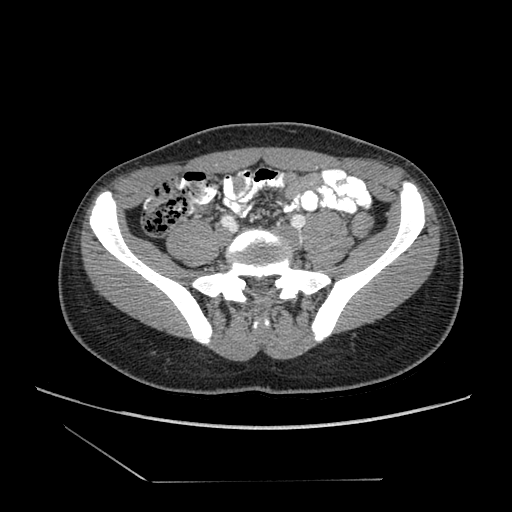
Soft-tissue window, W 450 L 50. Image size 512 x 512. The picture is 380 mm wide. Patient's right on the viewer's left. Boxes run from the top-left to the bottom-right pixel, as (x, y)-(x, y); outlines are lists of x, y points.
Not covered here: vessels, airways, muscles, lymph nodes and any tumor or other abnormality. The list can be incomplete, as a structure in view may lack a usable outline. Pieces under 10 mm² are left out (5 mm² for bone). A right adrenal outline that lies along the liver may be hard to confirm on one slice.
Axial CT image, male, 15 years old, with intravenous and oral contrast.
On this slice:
- Small intestine: outline (254, 166) (267, 166) (298, 175) (338, 168) (365, 182) (372, 205) (367, 208) (358, 207) (351, 213) (321, 207) (285, 214) (275, 203) (277, 190) (267, 189) (257, 194) (250, 211) (240, 219) (222, 203) (223, 177); 30.6 cm²
- Large intestine: outline (185, 170) (210, 172) (217, 181) (217, 190) (214, 196) (162, 237) (149, 235) (140, 224) (140, 213) (145, 199) (156, 186); outline (361, 210) (371, 214) (374, 219) (374, 222) (372, 228) (367, 234) (361, 238) (358, 238) (350, 230) (350, 221) (353, 215); 21.2 cm²
- Bones: outline (104, 192) (109, 192) (115, 203) (118, 227) (128, 249) (148, 267) (183, 286) (195, 300) (211, 327) (211, 335) (207, 343) (199, 341) (192, 335) (185, 318) (165, 293) (110, 253) (94, 233) (89, 223) (91, 211) (97, 198); outline (285, 259) (287, 259) (288, 266) (291, 269) (325, 274) (330, 280) (329, 283) (309, 294) (299, 290) (295, 297) (282, 298) (280, 294) (283, 289) (275, 285) (275, 281) (281, 276) (280, 274) (263, 274) (259, 277) (240, 274) (238, 277) (245, 282) (241, 291) (245, 298) (242, 302) (227, 300) (221, 292) (212, 297) (192, 284) (202, 276) (227, 273) (235, 262) (266, 266); outline (252, 229) (268, 232) (276, 239) (274, 241) (266, 241) (264, 239) (260, 241) (258, 240) (251, 242) (240, 250) (231, 251) (229, 249) (229, 246) (241, 233); outline (407, 182) (416, 187) (423, 204) (424, 224) (422, 228) (405, 250) (348, 300) (331, 332) (320, 340) (315, 339) (312, 324) (334, 284) (371, 265) (395, 239) (401, 217) (400, 196) (403, 185)
- Skin surface: outline (263, 122) (310, 124) (352, 136) (398, 154) (431, 181) (455, 226) (463, 262) (461, 298) (448, 334) (426, 359) (409, 371) (381, 383) (345, 391) (180, 395) (158, 391) (116, 371) (77, 341) (60, 306) (60, 255) (82, 199) (92, 185) (112, 168) (180, 138) (217, 126)